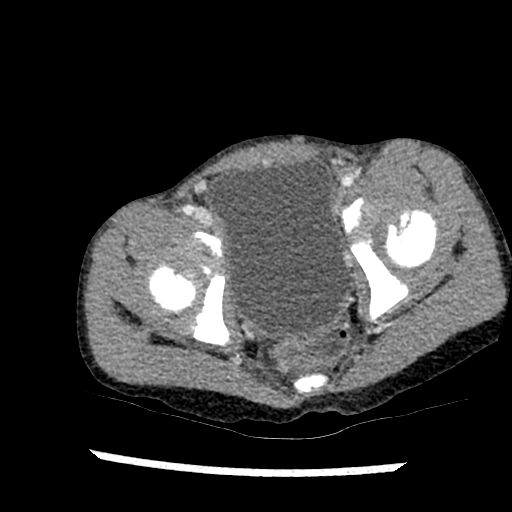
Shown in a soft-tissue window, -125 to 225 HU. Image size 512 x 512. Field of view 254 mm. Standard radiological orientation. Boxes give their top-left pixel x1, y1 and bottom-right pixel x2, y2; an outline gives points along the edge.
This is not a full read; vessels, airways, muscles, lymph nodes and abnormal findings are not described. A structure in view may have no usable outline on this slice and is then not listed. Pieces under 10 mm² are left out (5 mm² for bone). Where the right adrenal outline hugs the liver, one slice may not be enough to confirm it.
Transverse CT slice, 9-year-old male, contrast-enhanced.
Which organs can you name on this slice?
Right femoral head, urinary bladder, rectum and left femoral head.
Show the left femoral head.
Outline [410, 208, 419, 208, 433, 217, 436, 237, 432, 253, 424, 263, 413, 268, 404, 268, 396, 265, 389, 259, 385, 250, 385, 239, 387, 225, 392, 223, 399, 229, 401, 213].
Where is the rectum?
Outline [344, 320, 351, 326, 351, 340, 346, 352, 335, 363, 323, 368, 298, 371, 280, 371, 272, 363, 270, 353, 277, 342, 314, 336, 329, 330].
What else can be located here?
- Right femoral head: outline [161, 265, 166, 265, 176, 270, 192, 283, 196, 294, 192, 303, 188, 306, 177, 310, 166, 310, 159, 306, 152, 297, 149, 289, 149, 281, 152, 273]
- Urinary bladder: outline [309, 157, 321, 158, 333, 177, 336, 216, 353, 276, 353, 295, 342, 316, 322, 331, 299, 337, 266, 337, 247, 324, 236, 309, 226, 254, 210, 206, 208, 188, 213, 178, 226, 170]
- Other bones: outline [216, 275, 222, 276, 224, 280, 221, 300, 221, 315, 228, 333, 228, 338, 223, 344, 203, 341, 194, 336, 194, 327, 197, 325, 196, 317, 202, 311, 206, 291, 210, 281]; x1=196 y1=232 x2=221 y2=255; x1=295 y1=375 x2=324 y2=391; x1=342 y1=198 x2=362 y2=231; outline [359, 242, 368, 243, 371, 250, 386, 269, 407, 289, 407, 294, 404, 297, 375, 318, 372, 318, 370, 314, 371, 289, 368, 279, 351, 248, 354, 244]
- Skin surface: outline [277, 134, 310, 135, 348, 143, 411, 138, 436, 144, 458, 157, 476, 179, 510, 240, 510, 301, 494, 339, 457, 365, 369, 411, 353, 415, 314, 413, 279, 424, 212, 421, 154, 401, 123, 395, 104, 386, 94, 377, 82, 357, 76, 326, 80, 268, 96, 231, 124, 205, 171, 186, 220, 150, 250, 138]